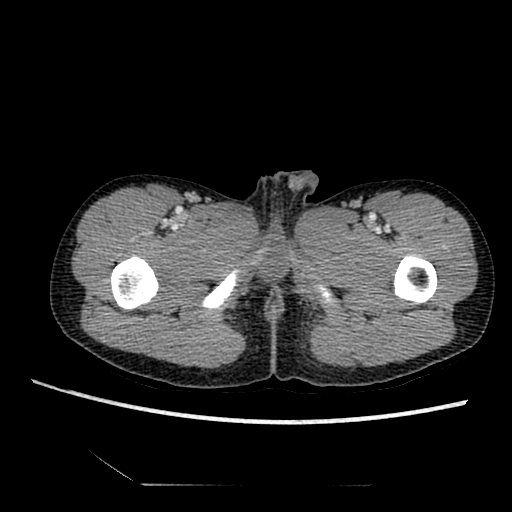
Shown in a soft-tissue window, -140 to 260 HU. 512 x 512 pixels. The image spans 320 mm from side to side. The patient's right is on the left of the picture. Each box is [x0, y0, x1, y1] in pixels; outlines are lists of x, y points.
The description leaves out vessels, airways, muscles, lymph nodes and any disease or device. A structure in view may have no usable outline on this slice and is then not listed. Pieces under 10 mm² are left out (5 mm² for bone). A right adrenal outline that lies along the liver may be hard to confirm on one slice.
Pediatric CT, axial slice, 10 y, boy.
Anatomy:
- Gonad (testis): [287, 169, 318, 192]
- Right proximal femur: [111, 256, 158, 308]
- Left proximal femur: [395, 256, 436, 302]
- Other bones: outline 235,270 235,284 229,295 224,299 223,302 217,307 209,308 204,306 203,301 205,298 229,274; [319, 285, 332, 302]
- Outer skin contour: outline 309,168 319,177 316,191 322,197 367,182 414,179 437,184 463,203 485,237 494,272 491,312 482,335 473,346 432,367 377,385 323,388 296,381 268,380 235,388 195,389 151,381 117,369 76,345 60,329 50,304 54,256 74,214 102,185 122,176 155,174 195,182 227,196 242,197 270,174